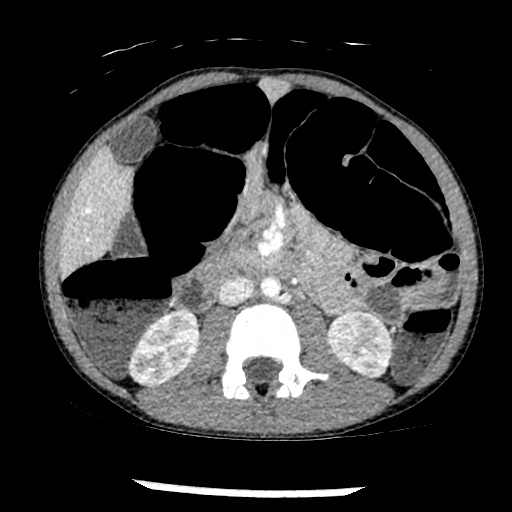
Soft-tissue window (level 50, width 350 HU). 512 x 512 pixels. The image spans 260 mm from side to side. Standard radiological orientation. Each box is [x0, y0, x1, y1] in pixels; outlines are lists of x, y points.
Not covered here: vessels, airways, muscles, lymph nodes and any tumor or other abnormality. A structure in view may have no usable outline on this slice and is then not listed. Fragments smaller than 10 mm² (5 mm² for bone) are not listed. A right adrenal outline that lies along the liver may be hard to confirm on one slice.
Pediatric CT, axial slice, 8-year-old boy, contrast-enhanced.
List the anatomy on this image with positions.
[{"structure": "liver", "location": ["outline 102,148 116,164 132,169 127,200 117,218 106,250 62,277 59,272 59,255 68,213 86,170"]},
{"structure": "gallbladder", "location": ["outline 134,116 145,116 154,123 156,128 155,138 150,148 141,158 135,161 123,163 117,161 111,156 108,149 108,143 114,130 123,121"]},
{"structure": "pancreas", "location": ["outline 240,245 248,246 258,254 267,256 267,260 256,263 245,263 240,261 225,262 223,260 224,254 231,248"]},
{"structure": "duodenum", "location": ["outline 277,260 285,261 291,268 291,272 284,279 275,275 263,280 242,276 229,277 217,286 214,300 206,309 200,312 195,312 185,307 178,307 173,303 178,285 193,271 215,270 233,262 254,266"]},
{"structure": "small bowel", "location": ["outline 126,205 128,205 130,208 143,251 137,254 112,255 109,252 110,246 118,221", "outline 266,78 316,88 328,94 290,131 284,145 285,179 301,208 347,244 405,265 425,265 452,251 457,252 461,262 461,281 454,303 413,307 397,323 389,323 362,310 326,315 301,288 291,263 285,258 274,257 284,243 286,227 284,208 278,201 273,207 271,222 263,229 257,244 233,245 223,252 217,267 199,267 214,244 230,229 248,180 246,156 268,131 273,102 260,82", "outline 382,118 392,122 402,130 428,161 447,200 453,230 442,207 432,196 378,165 370,157 366,148"]},
{"structure": "large bowel", "location": ["outline 229,82 254,83 270,100 265,134 243,158 247,178 237,208 228,228 210,246 203,259 176,282 167,309 143,330 131,350 123,377 113,379 94,363 78,339 64,303 62,282 76,268 94,259 144,253 145,247 132,210 131,188 136,168 161,141 158,109 172,96", "outline 334,96 348,96 377,112 377,123 364,147 365,154 381,169 437,204 454,241 451,250 425,263 405,263 349,243 317,221 298,201 285,169 288,140 316,108", "outline 430,307 449,308 452,311 451,323 445,341 431,366 419,379 409,385 398,385 392,375 391,358 400,326 410,312"]},
{"structure": "right kidney", "location": ["outline 178,310 191,312 197,322 198,339 190,360 179,372 158,384 139,383 128,370 136,345 152,324"]},
{"structure": "left kidney", "location": ["outline 351,312 360,312 376,318 389,334 390,359 385,370 376,377 362,375 344,364 336,356 330,345 328,330 331,324 336,318"]},
{"structure": "bone", "location": ["outline 264,304 278,307 290,317 299,341 299,364 310,372 326,374 327,377 309,379 303,385 301,393 295,397 290,393 287,396 278,396 277,392 283,385 278,378 283,368 282,361 270,355 249,356 241,367 246,380 242,385 248,396 228,398 224,395 222,378 229,358 226,347 233,323 246,308"]},
{"structure": "body surface (skin)", "location": ["outline 208,67 291,67 335,74 421,129 457,174 471,203 479,231 483,259 481,306 473,335 458,365 438,388 409,409 368,427 325,439 261,441 186,435 155,428 130,415 91,387 61,352 46,317 39,278 42,225 60,178 85,142 112,117 170,78"]}]